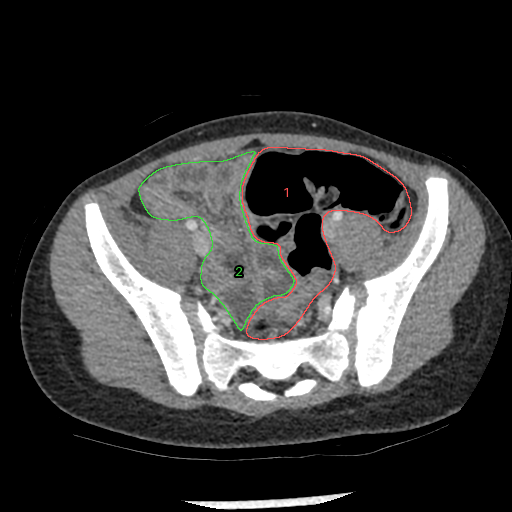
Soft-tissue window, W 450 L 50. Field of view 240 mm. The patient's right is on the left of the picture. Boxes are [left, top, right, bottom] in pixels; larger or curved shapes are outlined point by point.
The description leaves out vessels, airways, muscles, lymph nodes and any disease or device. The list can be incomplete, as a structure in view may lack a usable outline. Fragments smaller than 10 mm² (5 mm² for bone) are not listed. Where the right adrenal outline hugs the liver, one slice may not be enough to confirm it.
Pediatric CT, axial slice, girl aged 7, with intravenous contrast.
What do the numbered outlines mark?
1: large intestine
2: small intestine
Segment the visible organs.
The small intestine is at outline 251,151 255,153 239,192 243,215 256,241 277,246 279,257 294,281 286,293 257,304 240,330 224,306 201,283 201,265 212,246 205,223 197,216 177,220 151,216 140,199 138,188 149,175 166,166 222,161. The large intestine is at outline 267,147 325,149 363,156 403,184 409,197 411,215 403,228 388,232 365,214 329,211 323,217 322,230 335,264 331,281 287,333 258,339 246,333 254,312 264,302 286,296 296,283 280,255 280,247 253,235 242,203 246,174 258,152. The bones are at outline 90,203 98,206 111,237 133,268 146,279 179,295 180,307 193,335 201,376 191,394 183,394 172,385 141,320 100,268 86,228 85,208; outline 429,178 443,178 447,182 447,228 437,255 411,295 395,336 391,365 379,381 363,385 358,379 355,317 341,332 349,351 347,366 337,379 330,379 306,361 280,379 267,377 251,365 241,365 222,389 208,377 203,365 207,334 198,319 199,306 211,318 215,331 229,340 273,344 324,334 329,328 336,301 344,290 354,298 354,309 358,311 368,295 365,283 392,271 409,255 426,219 426,182; [240, 383, 273, 399]; [287, 380, 314, 395]. Skin surface at outline 264,111 297,111 334,118 443,160 473,181 510,226 510,302 489,358 472,390 447,417 410,431 253,449 208,450 163,445 107,431 69,415 44,393 35,380 24,354 20,332 20,303 26,271 52,216 81,182 171,134 217,118.